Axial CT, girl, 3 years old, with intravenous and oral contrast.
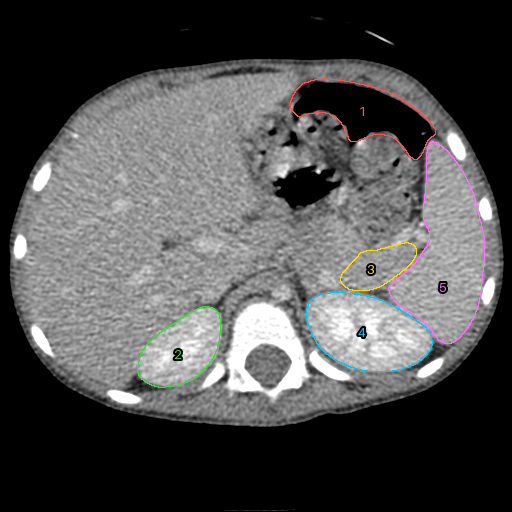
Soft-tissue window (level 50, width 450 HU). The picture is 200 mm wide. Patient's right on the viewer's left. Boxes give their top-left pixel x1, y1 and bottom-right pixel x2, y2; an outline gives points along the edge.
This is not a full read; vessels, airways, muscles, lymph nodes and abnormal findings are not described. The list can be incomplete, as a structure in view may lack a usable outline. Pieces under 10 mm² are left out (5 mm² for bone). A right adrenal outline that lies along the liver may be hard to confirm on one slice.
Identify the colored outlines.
1: small intestine
2: right kidney
3: pancreas
4: left kidney
5: spleen
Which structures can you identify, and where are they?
[{"structure": "spinal canal", "location": ["x1=248 y1=349 x2=286 y2=383"]},
{"structure": "liver", "location": ["outline [262, 73, 288, 74, 295, 78, 288, 90, 255, 114, 243, 133, 243, 160, 270, 228, 271, 244, 267, 254, 226, 290, 180, 311, 155, 327, 137, 347, 122, 386, 114, 387, 99, 381, 55, 351, 38, 324, 26, 294, 25, 267, 32, 226, 37, 204, 50, 179, 61, 159, 82, 138, 125, 108, 175, 88]"], "area": "about 77.7 cm² on this slice"},
{"structure": "spleen", "location": ["outline [432, 141, 446, 149, 463, 171, 475, 198, 484, 235, 478, 306, 466, 330, 451, 343, 438, 340, 424, 322, 398, 305, 388, 290, 416, 261, 429, 241, 423, 203, 426, 152]"], "area": "about 16.9 cm² on this slice"},
{"structure": "stomach", "location": ["outline [285, 154, 314, 156, 334, 166, 345, 178, 349, 193, 340, 212, 356, 241, 353, 257, 346, 265, 328, 270, 311, 265, 287, 244, 272, 218, 258, 191, 254, 174, 261, 162]"], "area": "about 12.6 cm² on this slice"},
{"structure": "pancreas", "location": ["x1=340 y1=242 x2=416 y2=290"], "area": "about 3.6 cm² on this slice"},
{"structure": "small intestine", "location": ["outline [322, 78, 364, 84, 394, 94, 418, 110, 433, 125, 435, 134, 427, 141, 421, 155, 413, 159, 388, 135, 373, 134, 350, 141, 341, 123, 328, 113, 297, 116, 289, 105, 295, 90, 304, 82]"], "area": "about 9.3 cm² on this slice"},
{"structure": "large intestine", "location": ["outline [275, 105, 282, 106, 295, 120, 315, 115, 330, 117, 343, 135, 344, 158, 335, 161, 319, 152, 301, 150, 258, 158, 249, 157, 244, 149, 246, 132, 260, 114]", "outline [372, 138, 382, 138, 395, 144, 418, 172, 411, 219, 400, 231, 383, 239, 373, 239, 366, 235, 352, 213, 354, 189, 350, 154, 357, 145]"], "area": "about 14.4 cm² on this slice"},
{"structure": "right kidney", "location": ["outline [202, 306, 214, 308, 220, 318, 219, 341, 209, 364, 193, 379, 178, 385, 158, 387, 141, 379, 137, 365, 145, 345, 159, 332]"], "area": "about 7.0 cm² on this slice"},
{"structure": "left kidney", "location": ["outline [330, 292, 366, 295, 395, 306, 426, 327, 432, 340, 430, 350, 417, 363, 392, 371, 361, 370, 333, 359, 318, 346, 306, 320, 309, 301]"], "area": "about 11.5 cm² on this slice"},
{"structure": "skeleton", "location": ["x1=14 y1=235 x2=26 y2=257", "x1=31 y1=325 x2=53 y2=355", "x1=32 y1=163 x2=50 y2=190", "x1=108 y1=390 x2=139 y2=403", "x1=204 y1=362 x2=224 y2=386", "outline [259, 303, 271, 304, 285, 313, 300, 342, 305, 370, 308, 374, 297, 388, 281, 389, 274, 396, 270, 392, 287, 373, 292, 361, 283, 349, 272, 343, 260, 343, 245, 357, 244, 369, 259, 384, 260, 390, 230, 390, 226, 386, 230, 378, 230, 369, 226, 360, 232, 348, 236, 320, 249, 305]", "x1=309 y1=350 x2=348 y2=379", "x1=418 y1=359 x2=442 y2=377", "x1=447 y1=133 x2=465 y2=159", "x1=478 y1=198 x2=491 y2=219", "x1=481 y1=279 x2=494 y2=304"]},
{"structure": "outer skin contour", "location": ["outline [242, 58, 319, 61, 346, 58, 396, 68, 425, 88, 469, 141, 487, 177, 499, 214, 503, 279, 485, 332, 461, 364, 438, 383, 395, 401, 289, 425, 210, 425, 128, 413, 93, 401, 57, 379, 32, 349, 12, 299, 8, 248, 22, 191, 48, 143, 81, 104, 115, 82, 160, 68]"]}]